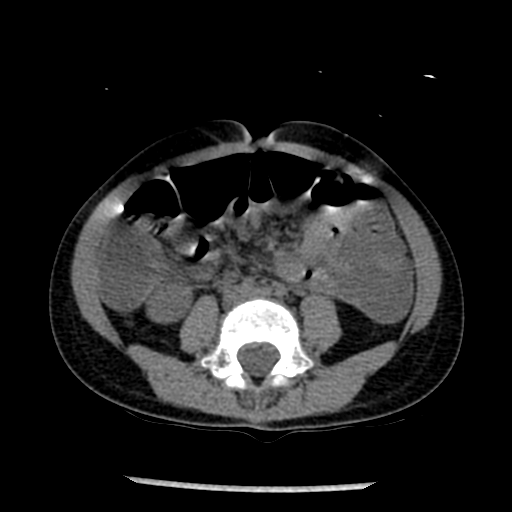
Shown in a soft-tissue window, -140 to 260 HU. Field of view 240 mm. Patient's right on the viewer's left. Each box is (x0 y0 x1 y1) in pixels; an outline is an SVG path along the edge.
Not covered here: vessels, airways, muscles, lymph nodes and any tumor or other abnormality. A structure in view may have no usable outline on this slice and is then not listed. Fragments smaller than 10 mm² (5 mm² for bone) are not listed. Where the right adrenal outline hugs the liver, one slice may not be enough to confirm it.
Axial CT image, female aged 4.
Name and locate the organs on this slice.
Large intestine at outline M241 151L254 153L247 188L229 203L217 221L201 225L185 215L170 219L130 218L159 244L165 258V271L138 308L120 311L105 304L95 288L96 265L110 226L123 215L121 207L127 197L157 174Z; outline M273 264H284L300 270L320 268L327 274L341 296L335 297L326 295L311 289L288 283L279 278L278 275L270 267Z. Small intestine at outline M261 148L283 150L326 162L377 186L384 193L394 216L395 229L407 244L414 267L411 305L402 320L382 324L345 301L329 271L321 264L302 267L282 260L272 261L279 246L301 232L306 219L303 211L272 217L251 241L226 225L219 240L225 253L223 262L207 282L190 281L181 276L166 277L165 251L157 237L138 220L167 222L186 218L199 227L214 226L233 201L248 192L255 153Z. Right kidney at (145 279 193 324). Bones at outline M258 299L277 304L290 314L297 327L299 346L313 363L300 373L284 376L283 382L275 384L273 380L276 376L271 371L280 359L279 350L268 341L248 342L240 346L236 353L244 386H229L225 378L216 376L208 367H204L202 360L210 357L217 349L221 329L228 314L239 305Z. The skin surface is at outline M208 120H229L253 132H266L298 120L330 126L370 148L425 205L449 243L463 290V335L459 351L445 378L426 397L391 415L339 429L293 433L252 429L210 431L182 427L127 411L97 395L70 370L54 340L48 311L52 266L68 225L89 197L133 156L179 128Z.